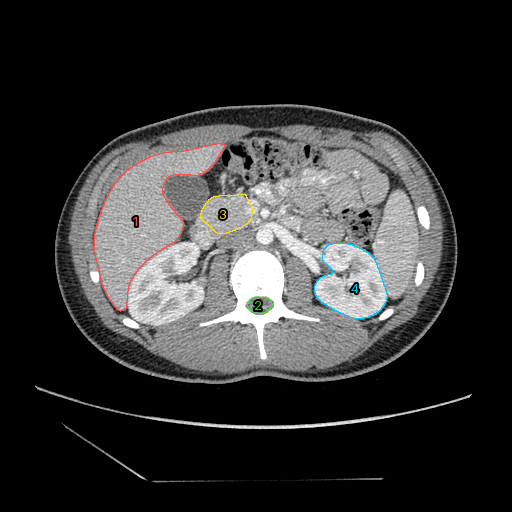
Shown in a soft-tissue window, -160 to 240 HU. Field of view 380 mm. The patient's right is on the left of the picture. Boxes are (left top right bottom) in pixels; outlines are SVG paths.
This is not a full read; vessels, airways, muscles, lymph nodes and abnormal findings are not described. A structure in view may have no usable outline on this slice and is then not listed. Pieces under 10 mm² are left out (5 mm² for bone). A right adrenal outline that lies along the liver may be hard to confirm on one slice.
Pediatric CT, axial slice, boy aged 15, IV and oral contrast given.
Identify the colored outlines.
1: liver
2: spinal canal
3: pancreas
4: left kidney
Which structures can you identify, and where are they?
- Liver: outline M216 143L224 144V147L206 171L198 175L174 174L165 180L162 192L183 222L181 233L137 270L128 286L126 308L116 309L102 286L94 252L96 224L112 186L126 170L150 156Z; 51.6 cm²
- Right kidney: outline M183 241L194 242L199 248V255L196 264L186 274L177 275L174 280L177 283H189L196 277L205 276L202 302L181 317L160 325H146L137 321L128 309L132 280L150 259Z; 25.4 cm²
- Gallbladder: (165 176 208 219); 8.0 cm²
- Duodenum: (189 223 213 250); 2.6 cm²
- Pancreas: (200 194 252 233); 8.9 cm²
- Large intestine: outline M245 137L284 139L321 146L327 150V158L322 166H307L274 180H261L246 185L238 173L227 170L221 162V155L225 147L232 141Z; (338 207 380 247); 26.5 cm²
- Spinal canal: (247 296 272 313)
- Small intestine: outline M345 148L359 152L379 166L387 174L389 182L387 193L380 202L358 208L344 206L336 212L344 232L340 240H325L317 244L309 242L275 219L268 208L250 193L262 182H276L307 168H322L332 152Z; 40.3 cm²
- Left kidney: outline M331 243L352 244L365 250L374 258L387 293L386 301L378 312L364 318H353L332 309L316 297L314 292L316 281L332 272L322 260L323 249Z; 22.5 cm²
- Spleen: outline M395 189L406 193L418 231V249L413 271L407 286L396 299L389 295L373 250L386 202L390 193Z; 19.0 cm²
- Bones: (91 272 98 280); (124 318 136 327); outline M256 250L266 251L277 259L283 271L282 302L288 309L306 318L281 316L276 321L268 322L263 328L264 357L260 355L256 328L251 323L229 319L215 320L231 312L236 306L237 298L231 283L234 265L242 256Z with a hole M258 295L267 296L274 304L269 311L261 315L252 313L246 307V302L251 297Z; (381 310 391 318); (416 265 423 283); (418 207 429 227)
- Skin surface: outline M259 104L316 106L368 118L394 128L415 147L441 186L455 226V273L441 311L425 333L391 362L367 373L334 381H295L260 375L232 383H182L151 377L117 363L95 347L78 328L58 284L54 256L56 231L74 183L99 150L126 132L198 110Z